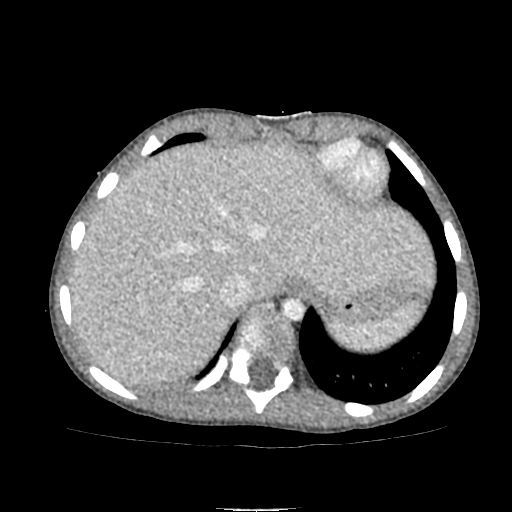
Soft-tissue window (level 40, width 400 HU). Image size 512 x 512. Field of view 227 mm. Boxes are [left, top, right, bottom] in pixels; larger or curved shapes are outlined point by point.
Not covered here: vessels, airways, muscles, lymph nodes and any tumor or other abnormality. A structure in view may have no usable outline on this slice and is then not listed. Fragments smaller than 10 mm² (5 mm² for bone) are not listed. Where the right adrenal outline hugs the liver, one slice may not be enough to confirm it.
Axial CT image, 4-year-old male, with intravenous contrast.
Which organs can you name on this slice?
Liver, right lung, spinal canal, esophagus, left lung, heart, spleen and stomach.
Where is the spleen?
Outline 415,300 421,302 421,310 415,322 397,339 378,349 353,349 339,342 330,330 329,325 332,321 344,324 366,324 374,322 395,313; 4.5 cm².
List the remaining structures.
- Liver: outline 256,143 283,143 303,148 318,179 350,204 387,203 405,212 423,232 435,263 430,294 422,295 413,283 405,280 387,281 363,291 323,294 306,280 292,276 273,291 245,299 233,312 207,358 182,377 160,383 137,383 101,368 80,342 71,300 71,277 76,257 101,208 132,171 161,154 183,147; 103.6 cm²
- Right lung: [161, 132, 205, 149]; outline 234,324 235,328 233,334 226,346 221,350 217,356 214,365 204,375 197,377 197,375 217,353 224,338 232,325; 1.5 cm²
- Spinal canal: [247, 354, 276, 383]
- Esophagus: [286, 280, 311, 294]
- Left lung: outline 389,151 423,189 443,227 455,265 451,332 441,358 410,391 383,403 345,401 321,389 306,368 298,339 308,309 311,307 315,311 328,338 339,348 360,356 372,356 389,350 414,331 428,311 438,282 438,262 430,236 412,212 390,194 388,183 392,169 387,155; 22.6 cm²
- Heart: outline 344,136 372,140 385,154 388,167 386,186 383,193 373,201 357,203 340,196 321,179 310,162 309,153 312,148; 8.0 cm²
- Stomach: [329, 282, 414, 322]; 4.5 cm²
- Bones: [60, 286, 71, 323]; [71, 222, 85, 249]; outline 91,367 95,367 107,374 135,397 126,397 102,383 90,372; [97, 173, 118, 197]; [142, 138, 160, 155]; [194, 356, 227, 390]; [230, 347, 250, 384]; outline 283,367 286,367 288,369 289,374 292,378 291,382 285,389 278,392 272,397 260,412 257,412 255,405 247,395 246,390 252,390 255,392 264,392 270,390 275,386 275,379; [345, 403, 372, 416]; outline 392,142 396,144 421,170 421,175 423,178 423,181 421,183 415,178 403,162 390,148 389,144; outline 438,366 441,366 442,370 437,381 431,388 422,395 412,401 408,401 412,392; [444, 221, 460, 260]; [454, 292, 466, 333]
- Skin surface: outline 204,108 264,115 299,112 355,114 390,129 421,162 445,197 461,229 478,294 478,325 471,352 456,378 432,402 384,425 333,434 251,425 192,425 165,421 120,407 92,390 71,369 54,335 49,292 56,252 72,213 101,170 139,134 169,116